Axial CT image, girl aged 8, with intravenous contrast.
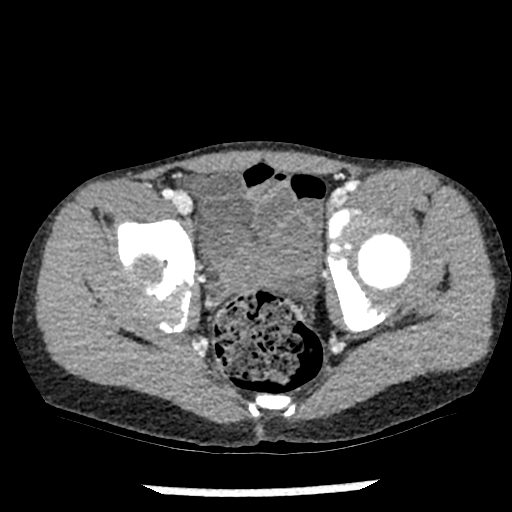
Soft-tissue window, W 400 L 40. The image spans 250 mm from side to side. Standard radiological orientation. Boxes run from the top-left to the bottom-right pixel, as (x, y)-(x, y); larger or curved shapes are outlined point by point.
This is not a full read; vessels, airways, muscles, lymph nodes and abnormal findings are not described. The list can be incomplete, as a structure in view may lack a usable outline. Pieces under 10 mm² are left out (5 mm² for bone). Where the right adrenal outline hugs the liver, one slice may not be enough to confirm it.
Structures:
| Structure | Location |
|---|---|
| Small intestine | outline (257, 161) (266, 162) (278, 170) (314, 174) (326, 182) (322, 204) (322, 261) (317, 293) (310, 303) (263, 286) (280, 281) (284, 276) (283, 263) (270, 253) (251, 246) (232, 245) (220, 249) (204, 262) (198, 252) (200, 206) (177, 187) (177, 180) (187, 174) (230, 174) |
| Rectum | outline (258, 288) (279, 292) (295, 301) (323, 342) (323, 372) (299, 389) (284, 393) (240, 392) (223, 379) (216, 367) (212, 323) (217, 311) (233, 296) |
| Uterus and cervix | (210, 247)-(282, 291) |
| Left femoral head | outline (379, 233) (394, 234) (409, 248) (411, 255) (410, 272) (405, 281) (397, 287) (387, 289) (376, 288) (368, 285) (360, 275) (358, 268) (358, 252) (360, 247) (366, 239) |
| Other bones | outline (163, 220) (175, 221) (185, 232) (191, 244) (195, 265) (191, 283) (183, 283) (166, 297) (159, 299) (149, 294) (147, 289) (162, 280) (167, 263) (145, 253) (126, 266) (118, 252) (118, 228) (126, 222) (147, 224); outline (186, 292) (189, 292) (190, 297) (187, 312) (185, 314) (185, 324) (183, 328) (179, 331) (165, 331) (161, 327) (163, 323) (173, 328) (184, 317) (184, 312) (182, 310) (181, 304); (256, 395)-(288, 408); outline (329, 258) (337, 260) (342, 258) (346, 261) (348, 270) (359, 285) (369, 305) (377, 312) (384, 315) (381, 321) (369, 328) (359, 331) (351, 329) (345, 323) (328, 264); (329, 210)-(349, 237) |
| Skin surface | outline (229, 142) (287, 142) (358, 157) (411, 162) (455, 180) (481, 202) (510, 255) (510, 300) (485, 367) (468, 392) (427, 415) (359, 439) (323, 444) (268, 443) (242, 448) (191, 445) (135, 433) (64, 411) (44, 397) (16, 343) (13, 316) (24, 258) (46, 217) (69, 193) (96, 176) |